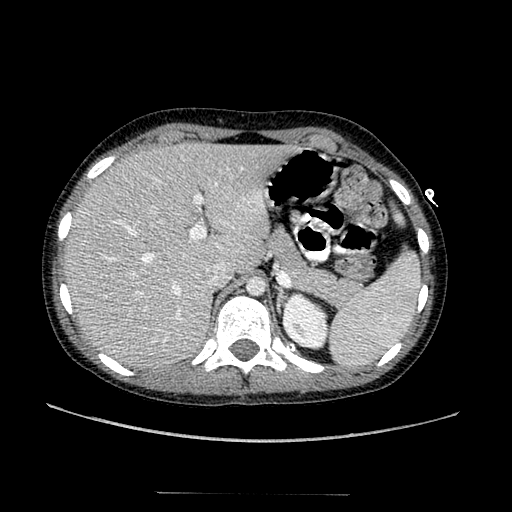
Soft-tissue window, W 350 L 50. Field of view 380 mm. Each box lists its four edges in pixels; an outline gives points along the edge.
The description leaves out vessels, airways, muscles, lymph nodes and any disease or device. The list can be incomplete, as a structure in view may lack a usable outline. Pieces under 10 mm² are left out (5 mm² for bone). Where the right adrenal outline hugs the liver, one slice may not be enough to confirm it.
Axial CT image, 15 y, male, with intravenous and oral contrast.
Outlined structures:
Spinal canal: left=228, top=339, right=259, bottom=361
Liver: outline (179, 143) (291, 144) (297, 147) (268, 173) (261, 186) (260, 196) (270, 224) (263, 258) (255, 268) (238, 272) (214, 292) (209, 325) (199, 348) (176, 365) (133, 367) (101, 352) (82, 334) (72, 311) (63, 265) (63, 245) (83, 195) (113, 163) (133, 152)
Spleen: outline (403, 244) (417, 253) (420, 270) (419, 293) (407, 332) (368, 364) (336, 363) (328, 350) (329, 331) (335, 315) (353, 296) (390, 267); outline (390, 198) (394, 200) (400, 209) (405, 220) (404, 226) (400, 226) (395, 222) (390, 211) (388, 201)
Stomach: outline (305, 148) (324, 152) (348, 162) (339, 172) (330, 196) (315, 204) (294, 204) (279, 209) (269, 208) (263, 197) (266, 182) (287, 159)
Pancreas: outline (278, 222) (283, 224) (300, 256) (309, 267) (329, 270) (339, 278) (351, 278) (361, 283) (362, 287) (337, 309) (309, 292) (293, 288) (289, 274) (280, 267) (280, 262) (274, 257) (268, 246) (268, 239)
Small intestine: outline (325, 204) (336, 205) (350, 219) (374, 233) (377, 236) (375, 246) (372, 249) (333, 253) (324, 263) (320, 264) (308, 260) (298, 247) (287, 211) (288, 209)
Large intestine: left=334, top=163, right=387, bottom=230; left=334, top=252, right=376, bottom=282
Left adrenal gland: outline (277, 286) (282, 288) (287, 294) (286, 299) (281, 304) (279, 318) (276, 310)
Left kidney: left=283, top=294, right=326, bottom=349
Bones: left=58, top=213, right=71, bottom=238; outline (62, 284) (65, 285) (67, 288) (70, 297) (70, 313) (63, 305) (59, 295) (60, 287); outline (110, 157) (112, 157) (113, 160) (104, 170) (95, 177) (88, 177) (89, 171) (98, 162); outline (99, 354) (104, 354) (132, 373) (130, 375) (123, 375) (114, 371) (100, 359); outline (239, 296) (251, 298) (266, 309) (270, 328) (270, 347) (278, 338) (289, 351) (322, 366) (323, 369) (319, 372) (307, 372) (277, 351) (275, 353) (286, 365) (282, 370) (262, 364) (254, 365) (247, 372) (232, 364) (218, 365) (207, 370) (206, 358) (193, 364) (192, 361) (208, 340) (217, 342) (216, 333) (221, 309) (231, 299) with a hole (242, 337) (253, 340) (260, 348) (246, 362) (237, 359) (228, 349) (234, 341); outline (397, 343) (401, 345) (399, 351) (391, 359) (381, 365) (378, 365) (382, 356); outline (391, 180) (397, 182) (404, 187) (410, 197) (409, 203) (406, 204) (401, 200) (393, 189) (390, 183); left=418, top=229, right=428, bottom=252; left=418, top=285, right=428, bottom=310
Skin surface: outline (172, 108) (218, 108) (244, 112) (308, 110) (340, 116) (360, 125) (380, 140) (430, 194) (447, 258) (445, 297) (427, 345) (395, 382) (375, 393) (327, 403) (188, 407) (151, 401) (116, 389) (68, 355) (50, 323) (42, 287) (42, 251) (52, 209) (76, 169) (106, 137) (136, 118)